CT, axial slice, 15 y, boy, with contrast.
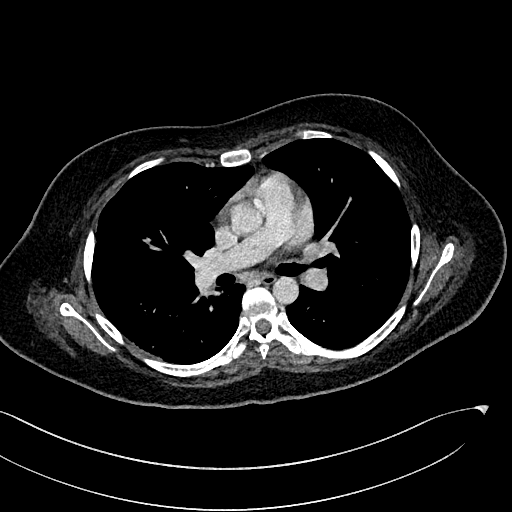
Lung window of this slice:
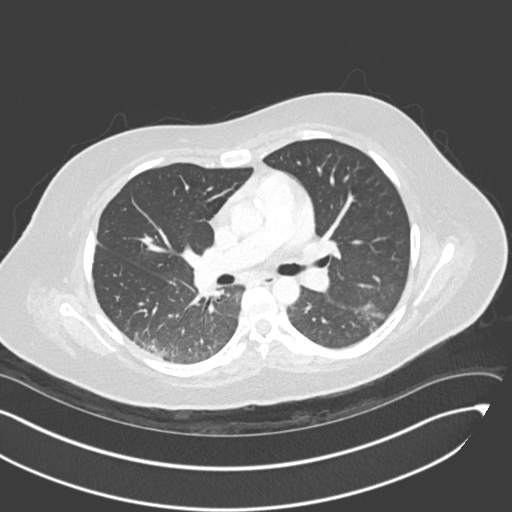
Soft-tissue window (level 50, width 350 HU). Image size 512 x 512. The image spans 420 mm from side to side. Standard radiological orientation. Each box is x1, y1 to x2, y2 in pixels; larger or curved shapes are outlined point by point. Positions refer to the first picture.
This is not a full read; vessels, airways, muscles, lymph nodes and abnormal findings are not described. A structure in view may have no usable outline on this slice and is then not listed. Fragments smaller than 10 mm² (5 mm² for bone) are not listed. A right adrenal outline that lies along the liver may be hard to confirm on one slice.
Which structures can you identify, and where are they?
| Organ or tissue | Where |
|---|---|
| Spinal canal | x1=256 y1=319 x2=270 y2=334 |
| Right lung | outline [178, 161, 206, 167, 253, 167, 250, 178, 216, 215, 213, 245, 201, 255, 190, 250, 184, 253, 194, 270, 194, 282, 201, 296, 207, 297, 214, 292, 216, 279, 222, 274, 231, 274, 245, 287, 237, 327, 230, 339, 207, 359, 187, 364, 165, 361, 121, 333, 100, 309, 91, 277, 97, 222, 106, 203, 133, 176, 149, 168]; about 152.5 cm² on this slice |
| Left lung | outline [313, 138, 330, 138, 364, 152, 393, 183, 409, 219, 409, 269, 397, 304, 374, 331, 352, 345, 337, 349, 309, 339, 290, 322, 286, 311, 298, 299, 301, 287, 316, 292, 327, 289, 330, 283, 328, 266, 314, 264, 329, 254, 336, 258, 340, 256, 336, 243, 330, 237, 352, 197, 347, 197, 335, 221, 318, 236, 314, 230, 314, 208, 306, 190, 287, 173, 273, 169, 263, 161, 265, 156, 291, 142]; x1=277 y1=263 x2=304 y2=275; about 123.3 cm² on this slice |
| Heart | outline [264, 170, 289, 177, 305, 191, 311, 206, 313, 230, 303, 242, 277, 259, 263, 265, 246, 266, 223, 252, 215, 240, 213, 225, 225, 204]; about 46.7 cm² on this slice |
| Esophagus | x1=262 y1=276 x2=275 y2=284 |
| Skeleton | outline [63, 303, 69, 304, 113, 349, 110, 349, 102, 343, 82, 320, 72, 315, 62, 315, 60, 312, 60, 306]; x1=83 y1=233 x2=94 y2=279; outline [97, 314, 106, 319, 119, 332, 122, 340, 121, 343, 114, 339, 100, 325, 96, 318]; outline [155, 160, 158, 160, 155, 164, 142, 169, 130, 176, 130, 174, 138, 166, 146, 162, 151, 162]; outline [254, 288, 263, 288, 271, 295, 277, 317, 284, 313, 288, 322, 305, 338, 320, 348, 333, 352, 356, 347, 402, 307, 404, 311, 394, 327, 380, 341, 355, 357, 331, 358, 301, 351, 295, 353, 275, 338, 264, 343, 268, 349, 265, 357, 262, 357, 259, 348, 263, 343, 250, 339, 251, 330, 243, 324, 239, 331, 246, 331, 235, 345, 244, 346, 241, 352, 227, 363, 207, 371, 187, 376, 172, 375, 157, 370, 145, 361, 147, 359, 188, 366, 203, 362, 217, 354, 230, 341, 241, 318, 246, 315, 243, 298, 248, 290] with a hole [261, 317, 271, 322, 271, 330, 265, 338, 256, 331, 254, 325]; x1=221 y1=150 x2=249 y2=165; x1=305 y1=132 x2=330 y2=137; outline [370, 152, 376, 154, 386, 162, 393, 171, 399, 184, 394, 181, 384, 171]; x1=411 y1=225 x2=419 y2=264; outline [448, 244, 451, 244, 453, 246, 452, 256, 448, 261, 442, 264, 435, 271, 426, 290, 421, 298, 415, 303, 427, 285, 428, 280, 440, 261, 444, 248] |
| Outer skin contour | outline [331, 93, 366, 96, 401, 112, 484, 197, 497, 215, 507, 245, 505, 265, 488, 303, 468, 325, 364, 383, 299, 399, 217, 409, 171, 409, 113, 399, 39, 367, 0, 342, 0, 262, 24, 233, 53, 179, 74, 157, 113, 136, 141, 128, 221, 124, 295, 98] |